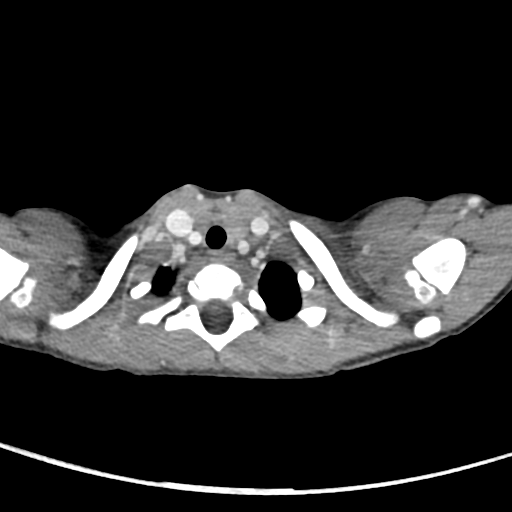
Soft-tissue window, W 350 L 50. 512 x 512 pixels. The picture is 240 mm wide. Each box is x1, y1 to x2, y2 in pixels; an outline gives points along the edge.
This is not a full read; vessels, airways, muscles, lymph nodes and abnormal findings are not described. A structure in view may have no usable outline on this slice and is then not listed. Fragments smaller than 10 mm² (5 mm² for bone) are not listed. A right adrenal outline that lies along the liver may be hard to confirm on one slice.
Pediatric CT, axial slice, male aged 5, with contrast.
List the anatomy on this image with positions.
| Structure | Location |
|---|---|
| Vertebral canal | outline [213, 301, 220, 301, 225, 304, 231, 313, 231, 321, 228, 326, 224, 330, 219, 332, 213, 332, 207, 329, 203, 324, 201, 317, 202, 308] |
| Right lung | x1=154 y1=268 x2=169 y2=290 |
| Left lung | outline [275, 262, 286, 266, 293, 273, 297, 284, 299, 304, 290, 315, 285, 317, 275, 315, 269, 309, 260, 292, 260, 281, 262, 279, 262, 275, 267, 266] |
| Esophagus | x1=207 y1=250 x2=234 y2=262 |
| Bone | outline [1, 249, 14, 258, 28, 265, 19, 283, 1, 299]; x1=12 y1=278 x2=34 y2=307; outline [133, 236, 137, 238, 136, 246, 117, 285, 105, 303, 91, 315, 69, 327, 60, 328, 52, 324, 51, 320, 53, 316, 62, 315, 74, 310, 93, 293, 109, 263, 121, 247]; x1=130 y1=281 x2=150 y2=298; x1=139 y1=297 x2=180 y2=323; outline [234, 302, 239, 302, 254, 317, 257, 323, 251, 329, 243, 331, 227, 342, 219, 350, 214, 348, 206, 340, 189, 328, 172, 330, 167, 330, 165, 328, 168, 318, 178, 314, 188, 306, 194, 305, 197, 308, 198, 315, 204, 329, 213, 335, 223, 334, 228, 330, 233, 321, 232, 304]; outline [211, 264, 219, 264, 225, 266, 239, 276, 240, 283, 233, 288, 231, 295, 226, 299, 220, 297, 210, 297, 205, 300, 199, 300, 194, 297, 188, 290, 189, 283, 200, 271]; x1=248 y1=290 x2=264 y2=310; outline [292, 221, 301, 224, 324, 245, 345, 284, 359, 299, 376, 311, 392, 315, 394, 321, 386, 326, 380, 326, 366, 319, 345, 304, 337, 296, 315, 262, 294, 235, 290, 225]; x1=298 y1=270 x2=313 y2=290; x1=298 y1=306 x2=325 y2=326; outline [446, 238, 456, 239, 463, 245, 465, 250, 463, 266, 447, 293, 442, 292, 438, 287, 429, 283, 435, 293, 430, 299, 424, 302, 416, 296, 414, 288, 405, 276, 409, 271, 415, 271, 419, 279, 427, 284, 427, 280, 414, 265, 413, 259, 425, 249]; x1=414 y1=316 x2=439 y2=337 |
| Body surface (skin) | outline [183, 186, 251, 190, 301, 212, 329, 218, 342, 217, 392, 197, 433, 198, 472, 193, 510, 201, 510, 296, 471, 326, 429, 347, 316, 378, 137, 375, 89, 369, 47, 355, 1, 346, 1, 210, 55, 208, 72, 214, 100, 232, 109, 232, 163, 195] |